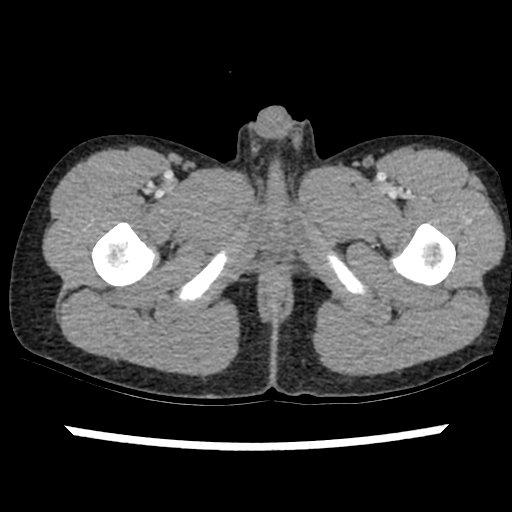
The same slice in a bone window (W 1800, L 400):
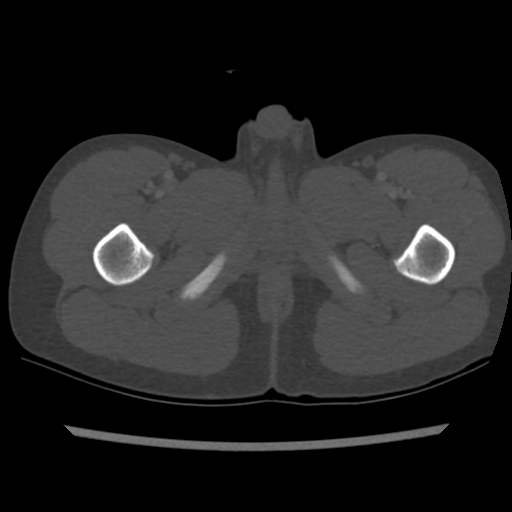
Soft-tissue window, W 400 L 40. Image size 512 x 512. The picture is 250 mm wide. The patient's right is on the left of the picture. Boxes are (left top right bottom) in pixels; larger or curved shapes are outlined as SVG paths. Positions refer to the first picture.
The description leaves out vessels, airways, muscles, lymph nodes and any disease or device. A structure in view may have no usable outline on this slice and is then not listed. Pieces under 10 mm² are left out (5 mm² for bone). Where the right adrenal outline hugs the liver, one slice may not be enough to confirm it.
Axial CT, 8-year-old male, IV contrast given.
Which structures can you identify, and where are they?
- Right proximal femur: outline M119 222L129 224L153 251L154 263L150 271L140 280L126 286L116 287L106 283L96 273L91 260V251L98 239Z; about 7.0 cm² on this slice
- Left proximal femur: outline M424 222L430 223L448 238L456 251L455 261L448 275L432 286L408 279L397 271L393 263L408 244L415 230Z; about 6.4 cm² on this slice
- Other bones: outline M222 252L226 260L219 273L208 287L200 296L194 299H182L180 297V294L183 287L201 272L218 254Z; outline M329 256H334L346 267L361 284L363 290L362 292H352L346 287L333 268Z
- Outer skin contour: outline M267 108H280L300 119L311 130L319 148L327 153L385 136L424 134L460 142L490 164L510 210L511 272L510 300L495 342L486 355L439 379L380 395L321 398L268 393L245 398L202 400L154 395L106 383L39 357L20 342L12 327L9 307L14 251L40 186L66 153L93 138L134 134L163 138L210 156L224 157L234 149L242 128Z